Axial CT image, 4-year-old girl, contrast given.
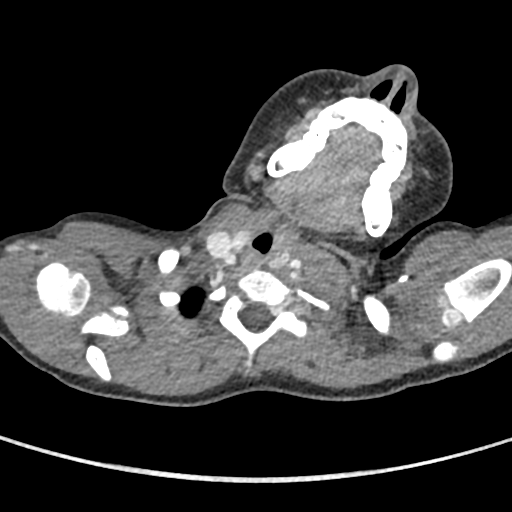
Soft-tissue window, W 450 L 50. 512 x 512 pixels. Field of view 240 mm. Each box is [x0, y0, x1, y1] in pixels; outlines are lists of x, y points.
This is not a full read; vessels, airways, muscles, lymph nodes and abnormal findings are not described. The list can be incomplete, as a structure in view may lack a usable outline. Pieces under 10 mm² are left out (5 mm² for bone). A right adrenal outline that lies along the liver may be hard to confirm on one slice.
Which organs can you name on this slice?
Esophagus and spinal canal.
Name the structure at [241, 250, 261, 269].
Esophagus.
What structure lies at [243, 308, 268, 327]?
Spinal canal.
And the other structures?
Bones: [36, 263, 89, 315]; [82, 313, 128, 336]; outline 90,346 97,347 103,353 110,374 110,378 108,380 102,378 86,359 86,352; [112, 307, 127, 316]; [158, 249, 179, 273]; [160, 292, 179, 307]; [209, 286, 225, 300]; outline 232,296 237,296 242,303 236,316 248,331 252,333 263,332 278,315 275,314 271,308 276,309 281,307 283,311 293,312 295,317 305,324 305,334 298,336 286,329 279,328 250,354 246,345 220,321 223,308; [239, 270, 289, 306]; outline 348,97 367,98 383,104 399,118 407,135 405,163 388,190 391,219 379,236 371,235 365,228 361,206 370,185 369,177 384,161 381,156 382,139 375,132 368,131 356,121 349,121 329,131 324,147 303,169 279,177 271,176 267,170 267,164 277,149 300,139 320,111; outline 299,289 314,298 323,301 328,305 328,308 324,309 309,302 298,294 297,291; [364, 297, 389, 332]; [434, 342, 456, 360]; outline 494,259 505,260 510,265 510,276 506,285 471,321 469,322 461,313 461,318 455,325 446,325 442,321 442,314 446,308 452,308 453,306 444,290 445,284 473,267
Skin surface: outline 389,68 401,68 409,73 419,107 447,144 452,162 448,214 465,224 481,224 510,214 510,355 462,375 371,399 326,401 275,392 251,392 203,405 174,407 112,399 74,389 38,369 1,342 1,237 43,228 82,212 115,214 161,228 187,226 199,219 217,198 247,128 263,103 278,88 313,70 374,73